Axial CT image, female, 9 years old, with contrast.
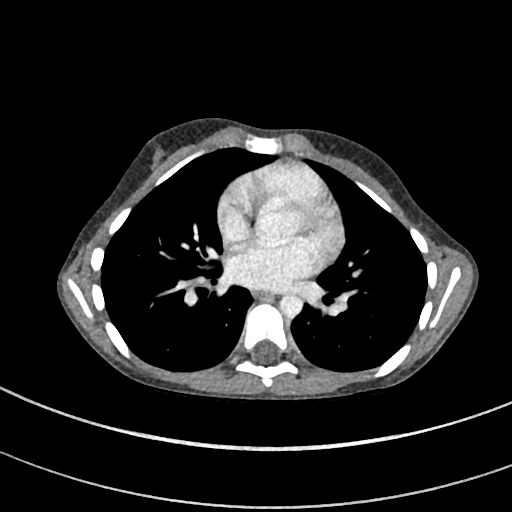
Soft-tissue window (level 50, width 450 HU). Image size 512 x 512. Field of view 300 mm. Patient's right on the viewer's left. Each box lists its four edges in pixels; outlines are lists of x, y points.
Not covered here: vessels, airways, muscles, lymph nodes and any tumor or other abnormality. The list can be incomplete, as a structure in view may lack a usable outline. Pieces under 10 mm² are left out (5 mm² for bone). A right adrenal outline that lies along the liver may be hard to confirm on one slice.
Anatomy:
Spinal canal: left=252, top=340, right=279, bottom=365. Right lung: outline (224, 148) (241, 148) (266, 155) (270, 160) (235, 176) (219, 195) (215, 218) (221, 237) (221, 252) (207, 244) (202, 248) (198, 227) (195, 223) (192, 226) (196, 243) (194, 249) (204, 261) (197, 266) (201, 270) (219, 267) (219, 274) (179, 279) (163, 293) (183, 291) (183, 301) (190, 308) (199, 300) (198, 292) (202, 289) (208, 296) (220, 297) (237, 286) (247, 290) (252, 300) (245, 312) (239, 337) (226, 357) (210, 367) (173, 371) (140, 358) (113, 323) (102, 291) (104, 254) (132, 210) (150, 192) (196, 158); about 71.8 cm² on this slice. The left lung is at outline (310, 162) (339, 172) (394, 217) (409, 233) (425, 264) (427, 286) (415, 326) (405, 342) (374, 367) (355, 371) (320, 367) (302, 353) (292, 335) (292, 321) (305, 305) (323, 315) (335, 317) (348, 308) (348, 299) (353, 293) (343, 291) (327, 303) (324, 297) (328, 292) (318, 282) (318, 277) (340, 255) (346, 236) (340, 206); about 53.5 cm² on this slice. Heart: outline (283, 157) (305, 163) (322, 179) (337, 203) (345, 235) (345, 243) (334, 261) (305, 290) (293, 294) (263, 291) (230, 281) (224, 271) (224, 245) (217, 222) (218, 202) (230, 182); about 46.4 cm² on this slice. The esophagus is at left=257, top=292, right=279, bottom=302. The nipple region of the right breast is at outline (154, 137) (167, 151) (167, 155) (150, 172) (149, 162) (152, 155) (152, 150) (149, 145) (149, 141); about 1.4 cm² on this slice. The skeleton is at outline (69, 279) (79, 288) (91, 312) (91, 317) (87, 316) (84, 312) (78, 299) (68, 283); left=91, top=248, right=103, bottom=270; left=92, top=285, right=103, bottom=310; outline (108, 322) (117, 330) (127, 347) (127, 357) (115, 346) (110, 339) (106, 330) (106, 324); left=109, top=208, right=129, bottom=233; outline (199, 152) (200, 153) (198, 155) (196, 155) (185, 163) (167, 178) (157, 184) (156, 183) (166, 172) (179, 162); outline (244, 362) (249, 362) (255, 366) (262, 366) (265, 368) (270, 366) (277, 366) (283, 362) (288, 362) (294, 366) (297, 371) (296, 373) (285, 371) (275, 375) (270, 378) (272, 382) (269, 386) (267, 386) (262, 381) (262, 378) (260, 376) (248, 371) (236, 369) (236, 367) (239, 364); left=244, top=304, right=286, bottom=349; left=246, top=137, right=278, bottom=153; outline (357, 183) (364, 185) (382, 199) (387, 204) (390, 211) (385, 209) (375, 201); outline (406, 345) (408, 345) (410, 348) (407, 355) (402, 361) (388, 373) (377, 376) (376, 374) (382, 365); left=410, top=229, right=427, bottom=252; left=419, top=302, right=432, bottom=329; left=427, top=262, right=436, bottom=288; outline (456, 267) (458, 267) (460, 270) (460, 276) (453, 286) (437, 322) (434, 326) (431, 327) (430, 323) (437, 313) (441, 300) (448, 286) (451, 273) (453, 269). Outer skin contour: outline (202, 118) (221, 118) (262, 128) (320, 130) (352, 140) (380, 157) (416, 203) (466, 249) (477, 269) (473, 297) (448, 338) (417, 371) (392, 387) (340, 399) (296, 403) (224, 401) (146, 387) (113, 367) (85, 340) (58, 295) (58, 276) (76, 238) (151, 139) (169, 128).